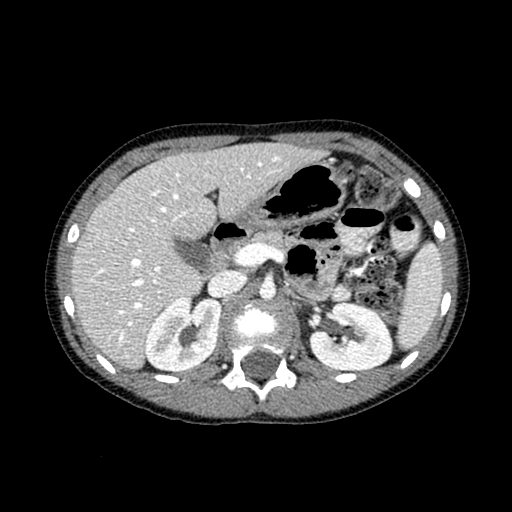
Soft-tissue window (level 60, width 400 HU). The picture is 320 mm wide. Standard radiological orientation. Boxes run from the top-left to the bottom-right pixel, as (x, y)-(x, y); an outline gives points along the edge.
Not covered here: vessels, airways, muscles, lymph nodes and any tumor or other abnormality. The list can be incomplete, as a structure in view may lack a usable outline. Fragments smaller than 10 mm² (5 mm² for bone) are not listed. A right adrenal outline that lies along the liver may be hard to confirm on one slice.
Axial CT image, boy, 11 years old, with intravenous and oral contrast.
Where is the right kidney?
Outline (183, 298) (190, 299) (189, 307) (192, 311) (206, 299) (219, 303) (221, 308) (215, 342) (211, 352) (199, 363) (180, 370) (165, 370) (155, 366) (148, 359) (147, 336) (157, 316) (168, 305).
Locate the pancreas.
Outline (275, 230) (279, 230) (282, 234) (284, 241) (284, 245) (282, 247) (277, 247) (266, 241) (251, 241) (233, 252) (232, 255) (235, 263) (240, 267) (251, 270) (252, 273) (250, 276) (244, 272) (232, 269) (227, 265) (227, 258) (231, 247) (235, 242) (245, 238) (248, 234) (252, 232) (268, 232).
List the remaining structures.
- Liver: outline (266, 142) (329, 153) (287, 173) (234, 219) (224, 221) (217, 207) (213, 211) (218, 219) (203, 235) (196, 239) (175, 236) (173, 244) (179, 258) (200, 276) (198, 291) (172, 299) (153, 317) (145, 334) (144, 360) (139, 368) (133, 369) (111, 359) (84, 331) (73, 292) (74, 254) (94, 210) (121, 182) (163, 158)
- Gallbladder: outline (175, 239) (205, 244) (209, 249) (211, 256) (210, 269) (206, 272) (202, 272) (183, 260) (175, 245)
- Duodenum: outline (224, 223) (240, 224) (245, 229) (245, 235) (243, 237) (236, 239) (231, 244) (223, 263) (216, 271) (213, 271) (213, 254) (209, 240) (211, 234) (216, 227)
- Stomach: outline (314, 162) (330, 164) (345, 175) (345, 196) (335, 212) (311, 221) (282, 227) (251, 228) (244, 223) (247, 212) (257, 201) (289, 174)
- Vertebral canal: outline (260, 353) (270, 354) (276, 359) (276, 365) (273, 374) (264, 379) (251, 377) (246, 372) (245, 369) (246, 359) (252, 354)
- Small bowel: outline (351, 204) (379, 210) (385, 214) (385, 219) (381, 230) (367, 240) (363, 252) (345, 255) (342, 259) (333, 288) (342, 283) (350, 299) (333, 302) (331, 294) (323, 301) (304, 297) (293, 290) (284, 278) (285, 233) (314, 222) (336, 221) (343, 209); outline (400, 213) (409, 213) (418, 216) (421, 220) (422, 226) (422, 234) (419, 245) (414, 252) (401, 262) (395, 256) (394, 243) (390, 234) (390, 225) (392, 220)
- Left kidney: outline (340, 303) (363, 306) (381, 319) (392, 343) (391, 353) (382, 363) (366, 369) (346, 370) (332, 367) (316, 355) (311, 345) (312, 334) (316, 331) (338, 339) (345, 335) (354, 342) (359, 342) (362, 338) (351, 325) (341, 325) (334, 319) (333, 308)
- Large bowel: (341, 160)-(354, 182); outline (375, 236) (384, 236) (391, 241) (390, 253) (395, 259) (396, 266) (395, 280) (404, 289) (396, 327) (389, 324) (372, 308) (358, 303) (343, 279) (342, 263) (344, 260) (364, 254) (369, 240); outline (364, 165) (370, 165) (376, 168) (388, 176) (397, 185) (402, 194) (402, 198) (395, 208) (389, 211) (384, 211) (375, 207) (363, 206) (358, 202) (355, 192) (355, 183) (359, 168)
- Spleen: outline (428, 239) (436, 245) (439, 253) (440, 298) (432, 321) (421, 339) (413, 347) (403, 350) (400, 348) (398, 330) (404, 307) (410, 265) (418, 249)
- Bone: (64, 296)-(74, 316); (68, 224)-(79, 242); (96, 354)-(115, 373); (155, 375)-(178, 383); outline (251, 307) (270, 313) (276, 325) (274, 330) (267, 335) (255, 335) (253, 337) (253, 347) (239, 361) (245, 379) (261, 390) (270, 380) (276, 378) (275, 373) (283, 359) (286, 367) (295, 376) (295, 383) (291, 387) (286, 385) (274, 386) (263, 399) (250, 387) (236, 386) (230, 389) (222, 382) (234, 366) (234, 354) (232, 350) (247, 343) (247, 338) (245, 336) (241, 337) (231, 327) (231, 320) (240, 310); (262, 343)-(282, 353); (335, 373)-(355, 382); (400, 351)-(418, 368); (404, 178)-(420, 197); (434, 221)-(445, 239); (441, 292)-(450, 314)
- Body surface (skin): outline (310, 119) (348, 120) (379, 132) (431, 177) (451, 205) (467, 251) (469, 294) (459, 330) (440, 361) (414, 385) (370, 409) (333, 421) (300, 425) (202, 425) (170, 419) (127, 403) (81, 373) (65, 353) (50, 322) (44, 276) (54, 228) (67, 202) (83, 181) (120, 146) (165, 126) (198, 122) (265, 124)